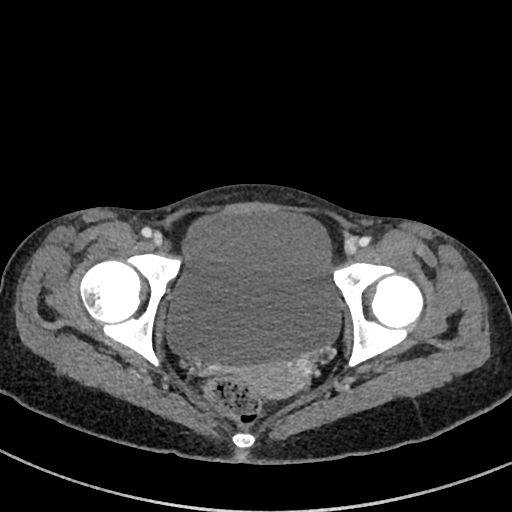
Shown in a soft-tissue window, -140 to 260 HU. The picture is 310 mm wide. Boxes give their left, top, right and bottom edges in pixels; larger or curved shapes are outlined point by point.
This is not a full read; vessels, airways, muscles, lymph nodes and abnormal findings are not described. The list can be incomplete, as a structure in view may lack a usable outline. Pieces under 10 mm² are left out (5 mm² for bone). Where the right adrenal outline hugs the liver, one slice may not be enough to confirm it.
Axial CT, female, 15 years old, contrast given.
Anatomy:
| Structure | Location |
|---|---|
| Right femoral head | outline (108, 261) (129, 267) (135, 272) (139, 280) (137, 307) (130, 315) (116, 322) (102, 321) (94, 317) (86, 308) (81, 294) (81, 285) (85, 275) (96, 265); about 10.6 cm² on this slice |
| Urinary bladder | outline (276, 211) (309, 216) (317, 220) (327, 233) (332, 252) (330, 279) (341, 307) (336, 339) (330, 345) (308, 351) (293, 361) (257, 365) (212, 365) (177, 355) (167, 342) (166, 322) (172, 293) (184, 265) (183, 242) (190, 224) (197, 218) (214, 213); about 84.4 cm² on this slice |
| Rectum | left=203, top=376, right=261, bottom=429; about 8.1 cm² on this slice |
| Uterus and cervix | outline (281, 362) (291, 364) (306, 376) (310, 381) (309, 385) (279, 399) (267, 400) (264, 399) (245, 379) (228, 372) (228, 369) (232, 367) (255, 367); about 7.0 cm² on this slice |
| Left femoral head | left=372, top=277, right=421, bottom=327; about 7.3 cm² on this slice |
| Other bones | outline (143, 254) (154, 254) (179, 260) (177, 273) (166, 283) (165, 291) (159, 299) (153, 318) (151, 345) (157, 359) (157, 365) (130, 347) (110, 337) (103, 329) (106, 325) (111, 326) (132, 319) (137, 320) (146, 311) (151, 296) (150, 283) (128, 261) (132, 256); left=233, top=434, right=253, bottom=447; outline (354, 263) (387, 266) (393, 270) (391, 273) (380, 276) (363, 289) (361, 292) (361, 311) (366, 321) (376, 323) (389, 330) (403, 330) (406, 335) (390, 348) (351, 366) (349, 361) (354, 343) (353, 321) (349, 306) (334, 280) (334, 272) |
| Outer skin contour | outline (234, 184) (272, 184) (294, 188) (356, 212) (427, 224) (465, 245) (488, 268) (510, 302) (510, 399) (442, 435) (396, 449) (319, 463) (247, 465) (197, 461) (121, 445) (72, 429) (1, 395) (1, 268) (30, 233) (54, 218) (78, 210) (101, 206) (149, 209) |